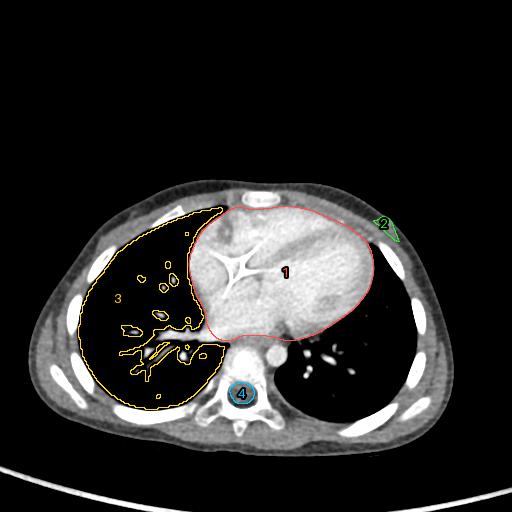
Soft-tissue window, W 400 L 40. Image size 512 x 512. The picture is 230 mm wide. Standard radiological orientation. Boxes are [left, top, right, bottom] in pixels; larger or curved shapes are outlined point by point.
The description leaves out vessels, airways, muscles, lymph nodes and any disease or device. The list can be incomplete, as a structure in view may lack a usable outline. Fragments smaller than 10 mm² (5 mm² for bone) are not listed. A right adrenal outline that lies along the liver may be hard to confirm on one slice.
CT, axial slice, female aged 3.
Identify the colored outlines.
1: heart
2: nipple region of the left breast
3: right lung
4: spinal canal
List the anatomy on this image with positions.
- Right lung: outline 218,207 222,211 197,231 187,254 187,277 193,298 203,315 199,326 191,329 186,325 175,329 169,325 155,329 146,343 119,354 141,350 143,364 130,372 136,374 145,370 146,381 150,367 177,346 177,358 186,364 202,344 224,346 221,362 207,382 178,405 145,409 124,403 96,380 82,356 78,326 88,291 116,253 139,236 193,212 with a hole 122,325 136,327 142,333 139,336 124,335; [149, 342, 169, 359]
- Nipple region of the right breast: [127, 210, 141, 219]
- Heart: outline 277,206 313,210 359,234 368,244 373,259 369,288 351,311 313,335 295,340 265,335 218,339 206,324 205,311 192,285 189,259 194,243 209,223 234,207 262,209
- Spinal canal: [229, 382, 254, 403]
- Esophagus: [244, 337, 269, 348]
- Left lung: outline 376,251 399,279 411,308 415,350 407,374 392,397 367,415 355,419 333,419 309,413 284,396 276,383 276,373 288,361 294,344 301,349 304,363 301,377 304,380 314,371 311,362 314,355 330,367 336,368 340,364 339,358 347,351 338,347 337,341 329,345 328,352 320,346 325,338 350,320 370,292 376,273
- Nipple region of the left breast: [373, 216, 399, 241]
- Skeleton: outline 54,366 57,367 63,373 73,389 82,399 84,403 82,406 79,405 52,376 51,369; [66, 297, 81, 331]; [72, 355, 93, 391]; [88, 248, 113, 279]; [115, 405, 193, 423]; [156, 208, 182, 224]; outline 239,349 250,350 259,359 263,370 267,401 273,409 281,414 283,419 281,428 274,428 262,419 251,419 245,423 243,430 238,433 235,429 234,420 223,415 205,425 199,423 198,414 200,410 216,394 232,354 with a hole 237,380 246,381 256,389 258,398 252,406 239,408 228,400 227,390; [244, 192, 277, 206]; outline 391,404 395,405 395,410 385,421 378,426 360,435 345,435 343,433 344,430 356,422 378,412; [381, 245, 403, 275]; [404, 398, 428, 418]; [407, 353, 425, 386]; [412, 300, 425, 331]
- Outer skin contour: outline 208,179 331,186 363,200 402,232 431,282 451,345 451,391 442,413 431,427 405,445 378,455 268,460 236,453 200,453 107,433 67,419 41,398 29,369 32,333 50,294 89,239 104,223 129,206 172,186